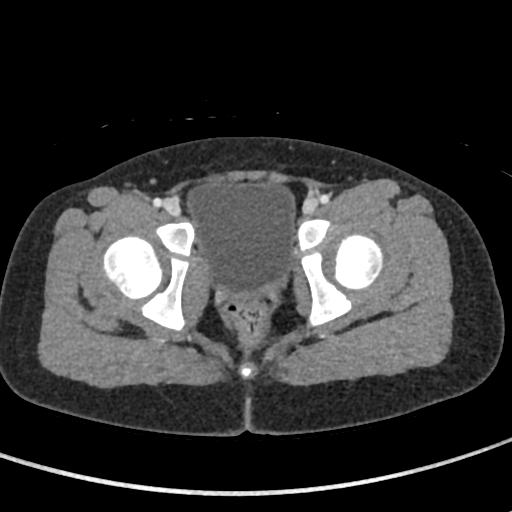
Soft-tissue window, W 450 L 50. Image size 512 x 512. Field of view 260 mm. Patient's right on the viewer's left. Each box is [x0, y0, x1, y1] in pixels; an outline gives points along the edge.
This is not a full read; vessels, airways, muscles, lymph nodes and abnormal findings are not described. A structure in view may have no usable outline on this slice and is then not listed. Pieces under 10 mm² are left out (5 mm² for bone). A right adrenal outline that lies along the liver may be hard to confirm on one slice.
Pediatric CT, axial slice, 5-year-old female, contrast given.
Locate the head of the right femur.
Outline 124,237 137,237 147,240 155,252 161,272 161,279 156,288 137,299 131,299 126,296 104,270 103,259 105,252 116,240.
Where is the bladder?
Outline 254,182 283,184 293,194 293,252 289,268 279,282 261,293 242,296 227,293 213,283 187,196 189,190 199,184.
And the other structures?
Rectum: [223, 301, 265, 338]
Head of the left femur: [334, 235, 381, 289]
Remaining bones: outline 175,258 183,260 187,265 181,287 181,313 183,323 178,329 161,325 147,317 142,310 145,304 152,297 150,294 153,291 156,294 160,293 169,285 172,276 172,262; [158, 222, 193, 255]; [298, 220, 328, 250]; outline 312,252 318,254 321,258 321,271 325,279 343,294 350,304 349,308 344,313 319,324 313,323 310,319 312,311 312,293 308,278 302,265 304,257
Body surface (skin): outline 219,136 276,136 345,148 400,168 454,199 468,214 485,244 503,306 503,345 497,363 486,379 452,399 359,427 309,435 240,435 212,439 139,432 73,417 35,405 3,383 0,375 1,272 33,209 52,192 144,152